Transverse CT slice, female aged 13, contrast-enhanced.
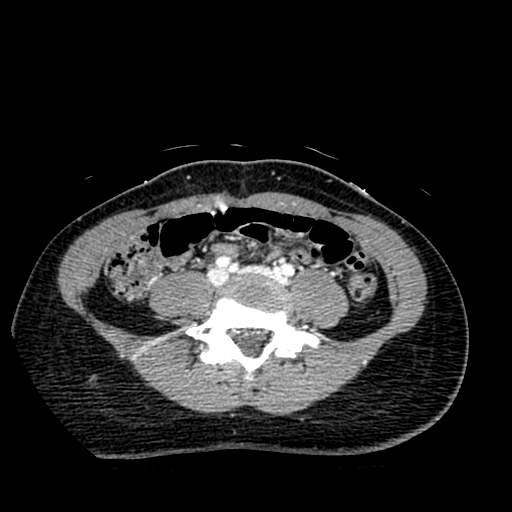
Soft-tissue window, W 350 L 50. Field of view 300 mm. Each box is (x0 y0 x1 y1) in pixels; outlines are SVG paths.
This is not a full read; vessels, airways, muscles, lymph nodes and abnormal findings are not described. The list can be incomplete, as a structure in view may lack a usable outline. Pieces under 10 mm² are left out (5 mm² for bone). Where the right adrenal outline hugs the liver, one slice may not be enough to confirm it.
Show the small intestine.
Outline M238 205L294 212L335 223L361 246L367 256L366 265L351 272L342 263L332 266L299 263L288 255L266 262L264 260L271 251L267 244L261 245L236 233H220L212 241L205 239L195 245L192 256L176 271L164 264L159 235L168 217Z; (210 243 244 255).
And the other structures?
- Large intestine: outline M161 220L158 233V247L163 260L161 274L151 286L146 298L133 303L124 302L117 298L106 285L103 274L106 256L110 250L133 233Z; (346 271 377 303)
- Bones: outline M229 299L266 313L284 312L285 322L296 331L314 335L318 339L317 346L304 343L301 350L294 353V357L277 356L275 354L277 349L274 348L264 361L248 374L250 379L246 377L248 371L237 360L214 364L202 361L200 355L209 349L208 344L189 335L186 330L194 325L203 324L218 305Z with a hole M236 327H261L271 329L274 334L262 354L254 359L244 356L225 333L228 328Z
- Skin surface: outline M264 158L306 162L356 184L409 221L438 250L459 287L469 325L467 367L455 400L426 431L389 449L362 455H294L240 448L184 452L136 461H116L95 455L66 428L44 400L12 334L16 304L40 253L57 232L87 210L169 168L195 160L255 161Z